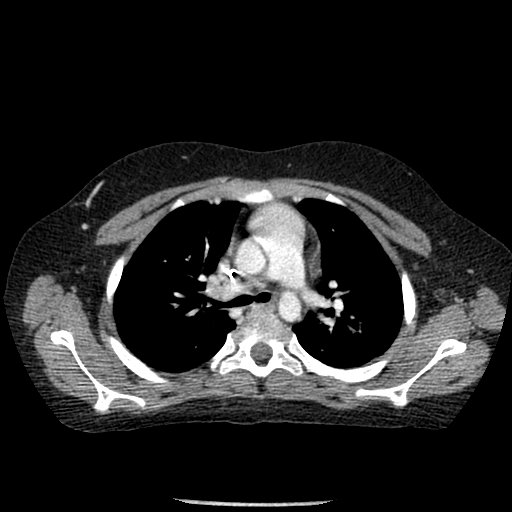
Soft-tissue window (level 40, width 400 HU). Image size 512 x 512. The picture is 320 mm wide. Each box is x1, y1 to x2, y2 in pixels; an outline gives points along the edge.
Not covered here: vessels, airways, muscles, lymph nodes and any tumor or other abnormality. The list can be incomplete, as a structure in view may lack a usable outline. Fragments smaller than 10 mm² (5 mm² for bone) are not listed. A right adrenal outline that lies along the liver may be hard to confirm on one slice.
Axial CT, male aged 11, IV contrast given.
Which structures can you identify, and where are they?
| Label | Position |
|---|---|
| Right lung | outline [195, 202, 210, 206, 237, 202, 239, 210, 231, 226, 227, 246, 215, 268, 207, 273, 204, 264, 210, 252, 210, 231, 205, 229, 199, 272, 196, 275, 185, 272, 196, 288, 194, 294, 202, 302, 183, 315, 194, 318, 199, 314, 205, 318, 218, 304, 220, 306, 215, 309, 225, 312, 234, 327, 224, 334, 222, 345, 208, 359, 181, 371, 167, 371, 146, 362, 124, 342, 114, 316, 114, 298, 124, 269, 150, 233, 170, 213] with a hole [189, 253, 192, 258, 188, 265, 183, 259] with a hole [174, 289, 184, 293, 190, 289, 192, 295, 188, 300, 178, 300, 171, 294] with a hole [176, 300, 182, 304, 178, 308, 153, 317, 153, 313, 170, 309, 168, 302] |
| Spinal canal | x1=252 y1=344 x2=270 y2=360 |
| Esophagus | x1=258 y1=302 x2=276 y2=312 |
| Left lung | outline [304, 200, 328, 202, 354, 214, 376, 240, 399, 280, 402, 307, 397, 332, 382, 352, 357, 365, 339, 367, 312, 355, 303, 347, 294, 330, 310, 314, 332, 335, 344, 311, 343, 297, 352, 290, 340, 289, 335, 278, 326, 282, 329, 294, 320, 290, 324, 276, 322, 241, 313, 223, 299, 209] with a hole [358, 320, 367, 328, 361, 337, 353, 335, 345, 327, 347, 323, 356, 326] |
| Bones | outline [60, 330, 65, 330, 71, 334, 73, 338, 74, 349, 77, 356, 83, 364, 83, 366, 93, 378, 110, 390, 120, 394, 135, 396, 142, 399, 144, 404, 142, 406, 134, 400, 127, 397, 115, 397, 110, 401, 105, 409, 102, 410, 96, 408, 95, 405, 98, 400, 98, 391, 90, 377, 78, 364, 72, 351, 68, 347, 63, 344, 56, 344, 50, 338, 50, 335, 53, 332]; outline [119, 260, 123, 261, 121, 275, 114, 290, 108, 296, 108, 279, 114, 266]; outline [111, 339, 118, 341, 129, 354, 141, 362, 162, 381, 156, 382, 146, 379, 130, 369, 115, 352, 110, 341]; x1=174 y1=200 x2=183 y2=206; outline [228, 335, 231, 336, 233, 341, 233, 351, 225, 355, 213, 368, 212, 363, 216, 359, 215, 356, 225, 344]; outline [254, 334, 256, 335, 257, 339, 251, 346, 249, 354, 257, 366, 264, 367, 268, 364, 273, 355, 273, 350, 268, 342, 270, 340, 275, 340, 281, 342, 285, 352, 299, 363, 301, 373, 294, 375, 283, 367, 276, 367, 265, 375, 256, 375, 242, 367, 234, 368, 230, 371, 221, 373, 220, 367, 222, 362, 235, 355, 239, 350, 240, 343]; x1=245 y1=190 x2=271 y2=201; outline [293, 336, 295, 336, 298, 344, 310, 356, 336, 370, 357, 369, 369, 366, 377, 362, 384, 362, 384, 364, 375, 375, 362, 381, 344, 381, 338, 379, 333, 375, 320, 375, 314, 371, 309, 370, 305, 364, 294, 353, 290, 351, 289, 345, 290, 340]; x1=326 y1=194 x2=341 y2=203; outline [448, 339, 454, 339, 463, 343, 465, 345, 465, 349, 461, 353, 450, 354, 439, 359, 428, 369, 421, 373, 407, 389, 405, 393, 406, 400, 403, 404, 396, 404, 386, 395, 357, 395, 357, 391, 361, 389, 388, 389, 405, 383, 428, 364, 435, 355, 441, 343]; x1=402 y1=275 x2=415 y2=323 |
| Skin surface | outline [183, 140, 259, 151, 327, 140, 369, 146, 408, 165, 452, 209, 510, 247, 510, 297, 499, 333, 477, 383, 446, 424, 422, 429, 313, 423, 175, 423, 128, 431, 87, 433, 68, 426, 57, 416, 22, 359, 4, 304, 4, 286, 16, 247, 34, 223, 64, 204, 116, 160, 148, 146] |